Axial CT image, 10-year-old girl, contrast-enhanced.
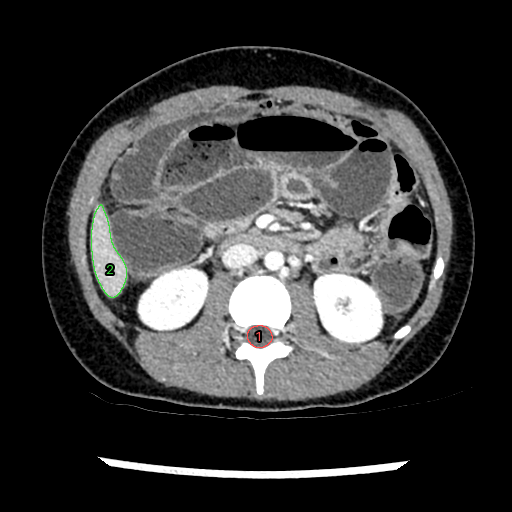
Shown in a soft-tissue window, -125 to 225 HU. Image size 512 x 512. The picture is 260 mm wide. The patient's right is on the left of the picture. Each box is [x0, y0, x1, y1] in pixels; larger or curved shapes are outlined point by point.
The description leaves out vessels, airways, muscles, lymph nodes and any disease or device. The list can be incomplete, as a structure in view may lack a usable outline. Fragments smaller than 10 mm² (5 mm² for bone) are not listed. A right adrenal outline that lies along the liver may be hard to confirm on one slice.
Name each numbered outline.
1: spinal canal
2: liver
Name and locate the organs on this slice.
Spinal canal: [247, 325, 272, 347]
Liver: [91, 204, 126, 297]
Duodenum: outline 237,234 281,236 298,243 302,247 302,252 300,255 296,255 276,248 258,248 248,242 234,242 227,246 221,254 218,257 216,257 215,253 220,242 226,237
Small intestine: outline 259,115 316,119 357,140 386,138 391,148 409,162 419,177 410,201 430,219 432,247 429,256 424,259 389,253 356,273 334,270 316,275 313,272 314,259 307,250 310,243 335,226 342,226 362,235 366,248 372,250 382,240 381,220 389,204 356,219 352,215 340,216 320,198 280,197 259,213 249,227 219,239 206,239 205,232 198,226 149,210 165,192 162,184 165,160 191,128 205,123 231,124
Large intestine: outline 249,100 269,100 277,105 300,103 320,108 365,122 375,127 381,136 356,138 315,117 264,112 228,122 204,121 192,125 162,160 162,193 149,204 147,211 202,232 201,248 190,260 156,275 131,276 114,243 110,227 110,218 118,210 120,202 110,189 109,179 120,157 138,137 160,124; [370, 256, 422, 312]
Right kidney: outline 181,268 193,268 205,274 208,284 205,299 197,314 183,326 171,330 154,329 139,317 138,301 159,276
Left kidney: outline 327,273 354,276 374,291 381,304 383,317 382,328 378,335 369,341 356,343 338,339 326,330 314,302 313,284 319,276
Skeleton: outline 262,276 271,276 281,282 289,296 291,306 283,329 272,328 263,324 242,327 237,325 229,311 234,289 249,277; outline 276,341 279,341 286,346 289,346 291,349 286,356 275,358 267,365 264,372 263,392 259,394 256,390 256,377 251,362 248,359 237,358 235,352 244,342 248,343 255,348 261,349; [395, 326, 410, 338]; [433, 258, 443, 278]
Outer skin contour: outline 231,46 304,50 337,60 382,80 403,93 423,112 457,165 473,216 474,253 469,291 455,331 442,355 422,376 398,391 351,407 280,413 183,407 131,397 106,387 77,361 60,334 44,285 42,226 50,188 70,146 103,106 136,82 189,56